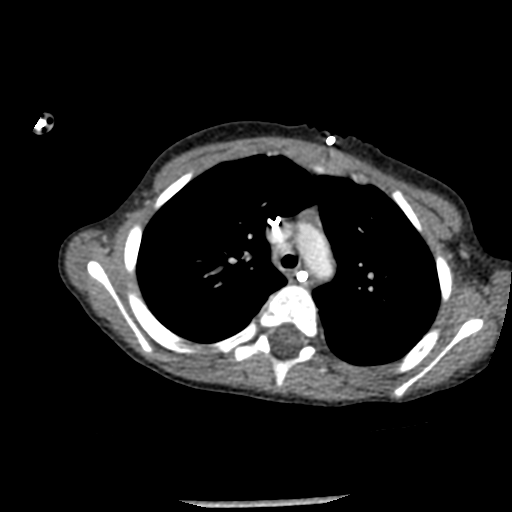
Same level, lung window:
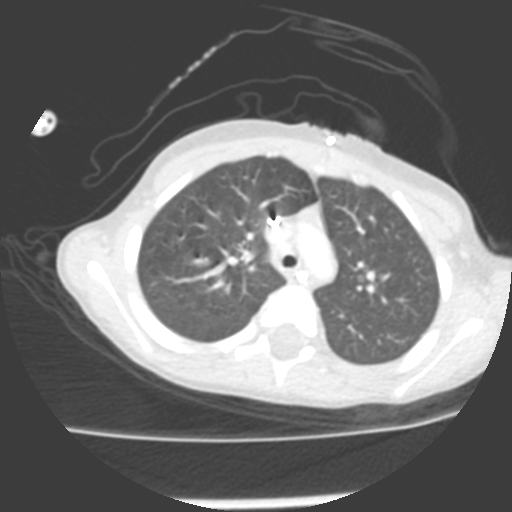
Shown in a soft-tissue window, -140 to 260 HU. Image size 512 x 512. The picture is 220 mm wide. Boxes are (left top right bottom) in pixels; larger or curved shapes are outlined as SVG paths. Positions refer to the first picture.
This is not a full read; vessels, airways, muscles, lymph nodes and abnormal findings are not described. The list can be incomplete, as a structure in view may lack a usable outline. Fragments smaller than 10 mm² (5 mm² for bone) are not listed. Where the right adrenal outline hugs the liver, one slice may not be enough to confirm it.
Axial CT image, boy, 2 years old, IV and oral contrast given.
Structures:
Right lung: outline M253 156H281L291 164V212L274 218L268 216L263 226L267 260L284 282L267 296L247 324L232 335L216 341L189 339L167 327L144 297L138 280L142 237L160 209L192 181L219 164Z with a hole M240 246L254 254L247 264H227L216 276L197 277L225 260L223 250L229 255L239 256Z
Spinal canal: outline M285 323L293 324L301 333L303 339L299 351L295 355L291 356H280L273 354L268 344V334L270 331L273 328Z
Esophagus: (290 267 312 286)
Thymus: (298 205 320 225)
Left lung: outline M303 170L314 180L319 176H329L376 188L403 213L431 255L439 286L435 315L416 342L396 359L360 365L338 356L328 344L313 292L334 279L338 262L324 228L320 205H300V173Z
Skeleton: outline M91 261L97 262L104 271L123 309L147 342L151 349L150 351H146L142 347L135 332L128 323L118 304L109 291L101 282L89 273L87 266L88 263Z; (124 226 140 271); outline M130 294H133L139 299L153 317L179 339L177 343L180 348H186L190 351H177L168 348L155 340L143 328L134 314L130 305Z; outline M186 174L191 175L189 179L169 198L157 206L156 202L160 195L168 187Z; (216 324 255 351); outline M262 335L266 337L268 345L271 348V354L273 357L281 363L295 360L299 357L301 350L305 347L313 348L314 352L309 358L303 361H296L290 365L281 383L278 384L274 366L263 355V353L260 350L241 360L236 359L235 356L236 348L243 346H252Z; outline M288 286L301 287L309 295L315 309V333L313 335L310 336L305 334L292 321H283L277 325L271 326L262 324L261 318L268 311L269 303L272 298Z; outline M397 191L401 194L415 214L420 225L419 229L410 220L394 198L393 194Z; outline M471 319H480L482 321V326L477 331L471 333L456 342L428 370L412 382L400 395L396 394L395 391L422 372L446 348L455 337L460 328Z; outline M434 331L437 333V337L435 343L426 355L411 368L401 370L400 368L407 355L426 335Z; (437 257 451 299)
Outer skin contour: outline M235 121L304 125L360 139L439 180L460 198L482 242L495 254L510 260L511 269L507 300L510 305L493 349L476 374L453 387L410 401L344 406L282 403L197 389L170 380L133 359L97 326L62 278L59 257L65 241L80 228L114 210L153 162L174 143L205 128Z